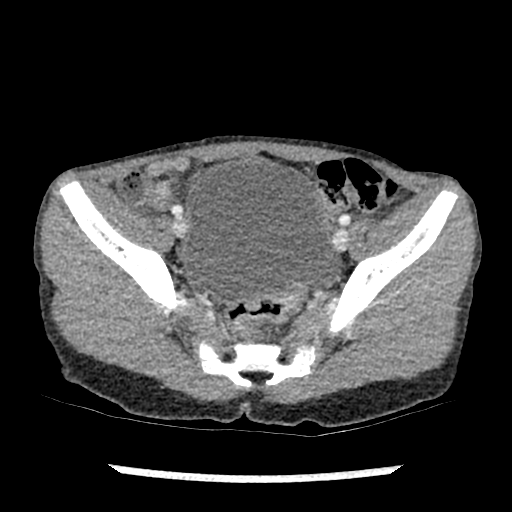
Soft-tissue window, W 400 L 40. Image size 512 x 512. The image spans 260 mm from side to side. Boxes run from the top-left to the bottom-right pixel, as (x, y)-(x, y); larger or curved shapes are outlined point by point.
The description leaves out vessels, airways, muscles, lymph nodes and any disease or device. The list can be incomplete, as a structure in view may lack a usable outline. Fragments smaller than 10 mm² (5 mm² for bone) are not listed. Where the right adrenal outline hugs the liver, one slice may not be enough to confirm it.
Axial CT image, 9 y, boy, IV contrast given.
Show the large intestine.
Outline (129, 170) (137, 171) (145, 176) (160, 196) (171, 196) (171, 204) (165, 208) (157, 208) (148, 204) (132, 204) (121, 199) (116, 191) (116, 181) (123, 173); outline (301, 288) (304, 288) (306, 291) (306, 296) (303, 304) (296, 314) (290, 315) (288, 307) (283, 297) (286, 294); outline (346, 156) (358, 157) (387, 174) (397, 183) (398, 190) (387, 204) (374, 213) (364, 213) (353, 205) (339, 212) (330, 229) (314, 168) (322, 160).
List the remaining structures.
Small intestine: outline (171, 157) (186, 157) (190, 161) (187, 168) (184, 170) (169, 169) (156, 177) (149, 176) (146, 173) (146, 167) (150, 162); (156, 180)-(170, 194)
Urinary bladder: outline (237, 159) (264, 160) (290, 166) (314, 185) (330, 240) (329, 262) (323, 275) (314, 283) (275, 296) (228, 301) (206, 294) (191, 279) (183, 253) (188, 189) (204, 172)
Rectum: outline (270, 298) (280, 298) (283, 301) (287, 310) (287, 319) (281, 323) (265, 323) (261, 327) (264, 336) (262, 340) (252, 341) (241, 339) (228, 330) (224, 320) (224, 308) (226, 305) (233, 302) (248, 302)
Bones: outline (73, 181) (80, 185) (102, 217) (122, 237) (160, 256) (176, 294) (174, 308) (154, 301) (82, 230) (60, 193) (62, 187); outline (202, 343) (209, 346) (222, 363) (227, 364) (231, 364) (236, 360) (235, 346) (238, 344) (276, 346) (279, 348) (279, 353) (275, 361) (282, 366) (292, 363) (299, 352) (298, 349) (309, 350) (313, 347) (315, 357) (309, 366) (309, 373) (302, 376) (290, 376) (271, 385) (267, 384) (266, 381) (273, 377) (272, 371) (260, 368) (241, 369) (238, 374) (251, 384) (249, 386) (240, 386) (226, 375) (204, 371) (199, 352); outline (443, 190) (450, 191) (457, 197) (433, 243) (396, 274) (367, 306) (355, 315) (351, 323) (337, 331) (331, 331) (330, 322) (335, 307) (357, 265) (396, 246) (420, 221)
Skin surface: outline (220, 135) (282, 136) (329, 142) (404, 168) (446, 175) (466, 191) (477, 215) (481, 254) (461, 356) (455, 376) (444, 393) (403, 411) (352, 425) (271, 426) (248, 421) (171, 421) (142, 417) (80, 387) (65, 375) (44, 330) (34, 262) (35, 224) (49, 185) (71, 168)